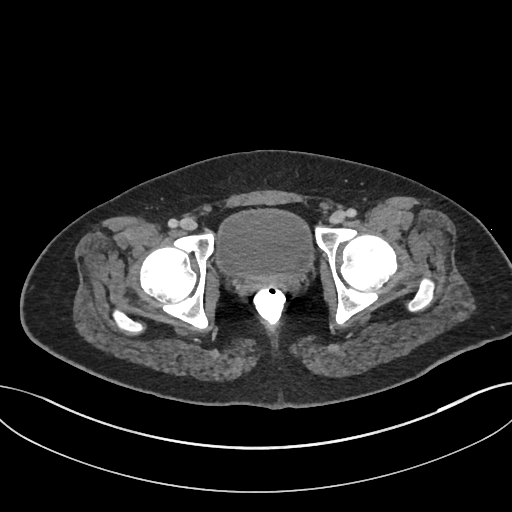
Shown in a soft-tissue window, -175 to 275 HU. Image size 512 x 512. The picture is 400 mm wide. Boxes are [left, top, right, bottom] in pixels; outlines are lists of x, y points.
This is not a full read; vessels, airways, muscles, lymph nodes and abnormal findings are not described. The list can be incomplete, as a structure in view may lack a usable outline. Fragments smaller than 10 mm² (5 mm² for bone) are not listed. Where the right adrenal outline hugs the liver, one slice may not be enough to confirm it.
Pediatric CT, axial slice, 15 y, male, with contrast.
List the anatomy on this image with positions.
Urinary bladder: outline 252,209 285,210 306,224 311,235 312,258 301,275 280,281 252,281 225,273 217,266 215,256 221,223 232,214
Rectum: [253, 287, 285, 323]
Right femoral head: outline 115,310 122,312 130,320 141,325 141,329 132,332 127,331 118,326 112,314; [141, 248, 195, 304]
Left femoral head: [341, 235, 396, 291]; outline 424,278 429,279 434,284 432,297 425,305 419,309 411,311 408,308 408,304 419,291 421,282
Other bones: outline 203,234 211,234 213,236 213,250 205,261 205,280 203,285 202,305 207,319 207,325 200,328 168,313 164,310 164,306 166,304 175,304 185,298 192,290 196,281 196,274 190,266 188,256 173,246 175,241 185,236; outline 320,227 348,228 356,232 357,236 343,249 340,271 344,279 353,288 363,292 374,292 377,295 377,298 373,302 342,323 336,320 338,292 328,255 316,241 316,229
Skin surface: outline 255,150 307,152 367,164 414,180 464,208 484,225 510,258 511,335 458,355 416,379 386,391 330,405 281,409 255,405 206,407 141,393 95,377 48,353 29,338 20,319 22,288 38,256 65,227 143,182 202,160